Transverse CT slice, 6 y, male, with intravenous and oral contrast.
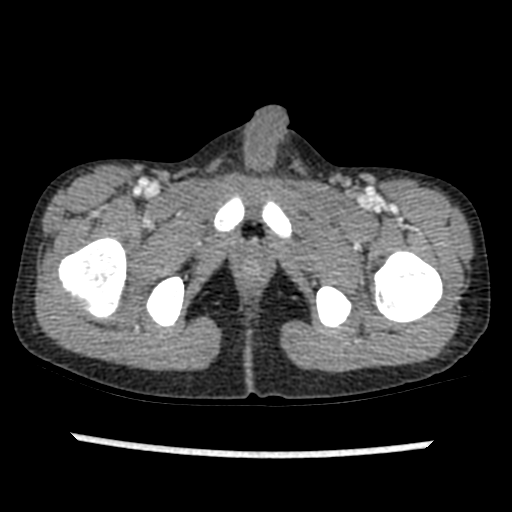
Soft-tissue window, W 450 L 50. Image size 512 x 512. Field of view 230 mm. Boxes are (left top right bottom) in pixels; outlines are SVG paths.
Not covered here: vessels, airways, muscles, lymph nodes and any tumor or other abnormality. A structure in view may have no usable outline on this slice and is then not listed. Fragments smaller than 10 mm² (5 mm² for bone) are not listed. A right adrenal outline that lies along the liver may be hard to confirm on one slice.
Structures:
The right proximal femur is at outline M102 239L115 240L121 246L125 258V276L114 310L107 315L97 316L73 300L60 279L59 266L65 257Z. Rectum: (241 257 261 282). The prostate is at (245 238 262 252). Left proximal femur at outline M398 252H407L419 258L436 271L441 283L440 295L431 308L415 318L403 321L384 315L378 308L375 299V273L390 256Z. Other bones: outline M176 276L182 281L183 284L184 291L182 306L180 313L174 323L169 326H162L152 318L147 310L146 304L153 290L158 284L168 278Z; outline M234 197H238L243 205V217L232 229L228 231H221L217 229L214 225V219L219 209Z; outline M269 201H272L276 204L288 219L291 225V231L289 236H280L264 221L262 217V212L264 206Z; outline M323 286H330L341 292L351 305L349 313L345 320L337 327L326 326L321 322L319 318L316 304V295Z. Outer skin contour: outline M267 107L281 110L318 152L335 163L419 172L447 182L465 196L481 225L490 280L488 320L468 352L437 375L380 391L323 399L228 400L176 399L123 391L73 374L30 352L16 332L12 302L28 224L46 188L62 173L87 162L107 159L178 160Z.